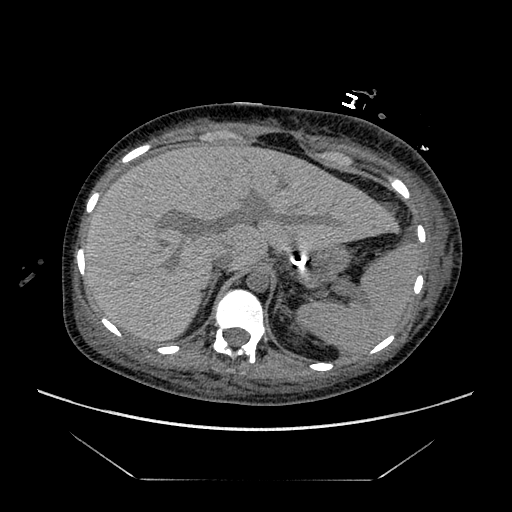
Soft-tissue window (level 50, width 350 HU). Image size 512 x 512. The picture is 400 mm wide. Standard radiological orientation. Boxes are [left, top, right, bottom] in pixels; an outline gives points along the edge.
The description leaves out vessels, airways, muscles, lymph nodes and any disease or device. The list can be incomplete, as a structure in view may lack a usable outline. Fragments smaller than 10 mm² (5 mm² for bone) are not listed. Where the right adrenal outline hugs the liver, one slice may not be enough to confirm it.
CT, axial slice, 15 y, female.
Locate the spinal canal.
At [223, 327, 248, 346].
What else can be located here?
Liver: outline 196,146 259,147 304,160 369,196 390,213 399,231 333,243 311,252 294,243 284,251 269,244 256,259 231,271 217,260 184,331 164,341 140,339 114,323 98,306 90,289 87,244 92,218 105,194 125,173 168,152
Right adrenal gland: outline 216,273 218,274 217,279 205,305 202,307 202,303 210,288 213,277
Left adrenal gland: outline 278,290 284,294 283,302 289,309 290,316 283,314 279,311 275,311 272,315 276,303 276,295
Stomach: [285, 244, 350, 289]
Spleen: outline 407,244 416,244 419,248 415,277 401,314 383,338 365,351 353,352 323,339 302,325 298,313 304,304 366,302 368,295 361,283 365,271 381,257
Pancreas: outline 339,276 344,276 354,285 361,287 365,292 366,299 364,301 360,301 347,295 342,295 334,292 331,288 331,282 334,278
Skeleton: [77, 250, 84, 272]; [87, 194, 97, 211]; [102, 319, 119, 334]; outline 142,146 147,147 144,152 128,161 124,161 124,157 127,154; [159, 346, 177, 353]; outline 235,290 248,292 257,300 261,307 263,333 255,345 253,361 250,360 249,355 243,349 243,346 250,339 250,334 242,327 225,327 221,330 221,335 226,342 226,348 230,352 229,354 217,351 214,348 216,334 221,328 216,318 218,305 225,296; [312, 363, 331, 370]; [372, 336, 392, 352]; [392, 180, 408, 197]; [414, 276, 423, 292]; [418, 226, 425, 241]
Outer skin contour: outline 232,102 352,114 379,124 422,155 453,207 461,235 461,266 451,298 416,348 395,368 368,385 328,399 293,405 236,405 190,399 154,389 106,369 84,355 68,334 62,309 62,249 72,207 89,174 119,140 139,126 176,110